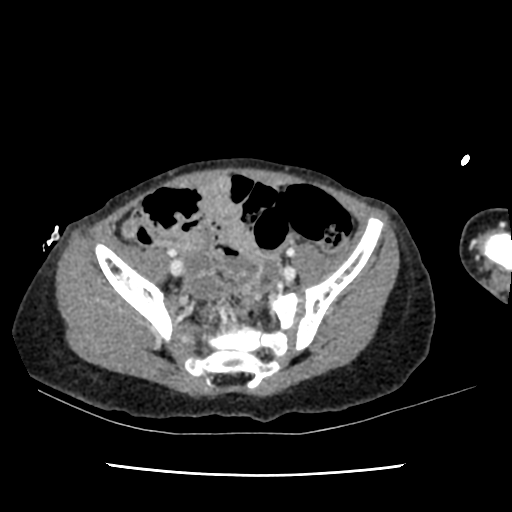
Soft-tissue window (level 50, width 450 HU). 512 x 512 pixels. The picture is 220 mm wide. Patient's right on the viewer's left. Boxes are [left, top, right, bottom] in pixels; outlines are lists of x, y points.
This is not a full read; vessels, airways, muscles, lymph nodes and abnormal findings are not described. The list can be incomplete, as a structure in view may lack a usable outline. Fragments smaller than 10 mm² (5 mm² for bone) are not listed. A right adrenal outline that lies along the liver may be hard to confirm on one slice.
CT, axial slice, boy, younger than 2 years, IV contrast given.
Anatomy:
- Small intestine: outline 229,173 247,176 253,182 240,202 237,214 237,219 246,228 252,227 263,211 275,207 298,237 283,250 281,277 265,296 256,299 232,287 222,297 197,302 182,285 183,263 178,251 171,247 162,255 142,249 124,237 121,223 145,195 159,187 199,187
- Large intestine: outline 232,289 235,289 244,296 252,299 258,305 258,313 252,322 250,323 242,320 236,314 232,305 226,299 226,296; outline 257,181 275,187 307,182 329,192 347,209 353,219 354,229 350,238 339,249 325,252 303,237 275,205 263,209 250,226 244,225 239,219 242,210 240,204
- Bones: outline 98,244 110,249 132,271 159,291 161,301 172,324 168,340 153,329 152,324 128,303 108,281 96,255 95,249; outline 243,328 249,328 262,334 281,332 287,338 287,348 282,355 277,355 271,347 263,345 249,352 264,365 275,361 279,366 276,371 264,377 255,387 248,387 249,382 255,377 255,374 249,371 213,372 205,369 201,374 193,375 186,369 185,363 188,359 203,360 218,350 210,343 211,339 234,329 237,331; [272, 294, 296, 329]; outline 370,218 376,218 382,223 379,236 370,256 358,274 328,306 312,340 305,347 299,350 296,349 298,326 305,315 307,291 326,282 347,260 359,243; [484, 233, 511, 269]
- Skin surface: outline 204,160 261,160 291,166 378,200 397,213 427,271 435,315 431,341 423,360 396,389 345,411 291,415 271,421 219,416 144,419 87,405 51,389 30,372 18,348 14,322 20,303 57,236 67,226 119,194 177,168; outline 491,210 510,216 508,220 511,234 511,282 510,292 507,293 496,293 481,285 466,268 460,253 460,242 466,225 475,216